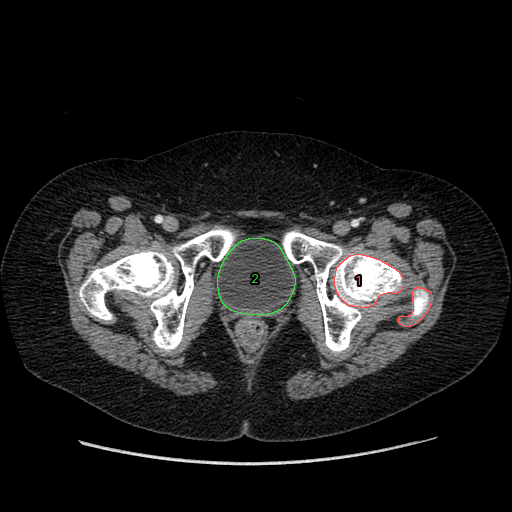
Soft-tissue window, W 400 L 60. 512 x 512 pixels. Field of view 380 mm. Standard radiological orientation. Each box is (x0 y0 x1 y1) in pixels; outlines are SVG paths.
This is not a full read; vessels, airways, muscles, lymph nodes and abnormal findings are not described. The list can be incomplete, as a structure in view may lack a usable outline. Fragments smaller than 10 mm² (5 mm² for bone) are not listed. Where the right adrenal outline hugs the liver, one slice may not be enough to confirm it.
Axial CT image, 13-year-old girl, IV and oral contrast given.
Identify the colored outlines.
1: upper left femur
2: bladder
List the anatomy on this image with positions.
[{"structure": "upper right femur", "location": ["outline M141 252L158 253L168 259L173 270L169 288L162 295L153 299H146L126 289H111L103 294V302L111 313L112 319L103 321L90 313L80 298L82 284L95 271Z"]},
{"structure": "bladder", "location": ["outline M248 238H264L275 242L282 250L295 277L289 300L281 309L272 313L247 314L233 311L222 303L218 294L217 277L224 258L238 242Z"]},
{"structure": "rectum", "location": ["(235 316 268 353)"]},
{"structure": "upper left femur", "location": ["outline M353 254H362L379 259L395 268L403 278L401 290L397 293L381 294L376 302L370 306L360 307L346 304L336 292L334 276L336 267Z", "outline M416 287L424 288L431 293V303L425 315L417 323L410 326H403L398 322V317L407 316L412 312V291Z"]},
{"structure": "remaining bones", "location": ["outline M212 230H224L231 234L232 240L229 248L218 261L212 260L205 254L197 259L192 277L193 289L184 316L182 338L171 349L160 347L154 339L158 321L151 305L157 298L167 295L172 290L179 296L184 290L186 282L182 264L174 251L178 246Z", "outline M290 232H297L337 246L341 250V254L329 267L325 287L329 300L337 296L346 305L359 312L360 318L351 329L349 343L344 349L334 351L325 343L324 316L318 298L317 291L320 288L317 285L316 268L309 260L294 263L289 259L283 244L286 235Z"]},
{"structure": "body surface (skin)", "location": ["outline M236 131L277 132L314 138L382 168L435 176L471 197L491 221L510 262V292L499 332L480 364L452 385L385 419L345 433L304 441L246 438L197 441L155 433L124 423L34 375L26 366L12 332L2 297L0 272L1 255L18 218L33 196L57 175L80 164L107 158L139 160L204 136Z"]}]